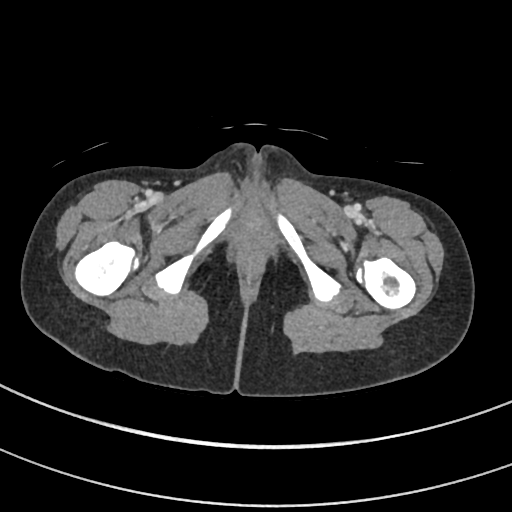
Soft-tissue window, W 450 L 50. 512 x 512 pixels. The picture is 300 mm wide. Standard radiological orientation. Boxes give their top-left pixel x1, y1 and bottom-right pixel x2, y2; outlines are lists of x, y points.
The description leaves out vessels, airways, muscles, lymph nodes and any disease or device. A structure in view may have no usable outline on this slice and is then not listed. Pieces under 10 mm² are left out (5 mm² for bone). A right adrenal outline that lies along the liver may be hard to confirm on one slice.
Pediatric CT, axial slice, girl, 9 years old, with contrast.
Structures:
Upper right femur: outline [113, 241, 133, 248, 138, 258, 138, 265, 126, 275, 116, 289, 108, 294, 99, 295, 87, 290, 77, 281, 75, 276, 76, 266, 86, 255]. The upper left femur is at outline [381, 258, 388, 258, 392, 261, 407, 273, 415, 284, 415, 290, 411, 299, 400, 307, 389, 308, 382, 305, 356, 278, 358, 268, 362, 263, 365, 261, 376, 261]. Remaining bones: outline [189, 255, 192, 256, 191, 262, 183, 278, 179, 290, 176, 293, 169, 293, 159, 286, 156, 280, 156, 275, 173, 263]; outline [226, 210, 229, 210, 230, 214, 223, 229, 202, 248, 196, 250, 198, 243, 208, 227, 220, 214]; outline [280, 216, 284, 217, 291, 224, 299, 237, 305, 253, 309, 259, 339, 285, 339, 290, 329, 300, 322, 301, 318, 299, 314, 294, 308, 274, 301, 259, 280, 229, 278, 224, 278, 218]. The body surface (skin) is at outline [238, 143, 276, 146, 313, 172, 379, 182, 422, 196, 439, 206, 459, 231, 473, 273, 471, 320, 457, 347, 437, 365, 422, 373, 376, 387, 307, 397, 248, 397, 161, 387, 100, 369, 66, 351, 32, 322, 20, 289, 22, 261, 38, 217, 63, 186, 85, 174, 110, 168, 187, 168].